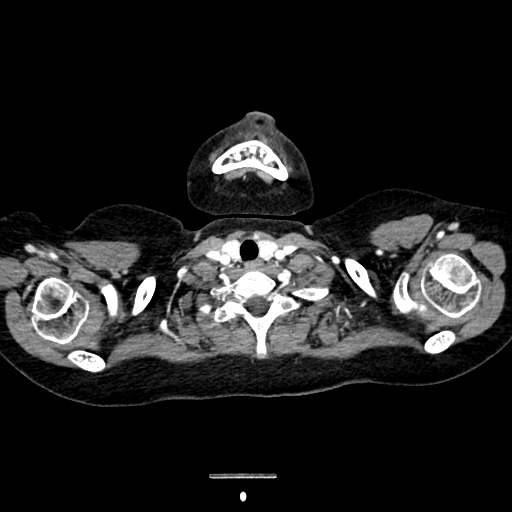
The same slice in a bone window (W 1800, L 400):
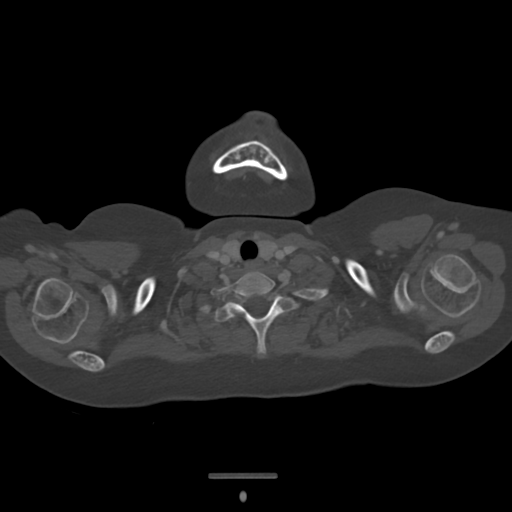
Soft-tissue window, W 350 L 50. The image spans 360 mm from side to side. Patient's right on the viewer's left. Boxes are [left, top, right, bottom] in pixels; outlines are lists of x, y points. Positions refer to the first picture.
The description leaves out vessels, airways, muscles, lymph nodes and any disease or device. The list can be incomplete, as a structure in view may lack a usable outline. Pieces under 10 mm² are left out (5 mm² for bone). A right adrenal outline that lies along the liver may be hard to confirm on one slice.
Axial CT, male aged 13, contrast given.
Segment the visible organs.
Spinal canal: outline 257,295 263,297 268,305 266,312 263,315 253,315 246,308 247,300
Esophagus: [243, 259, 263, 267]
Bones: outline 49,278 65,282 89,302 89,313 86,319 75,335 65,343 42,337 32,324 32,307 36,291 40,284; outline 78,350 98,356 104,363 103,367 98,370 92,371 76,364 70,359 69,356 73,352; outline 108,285 113,288 117,298 117,307 114,313 110,312 108,303 102,291 102,289; outline 147,278 152,278 155,282 153,293 143,309 135,313 133,310 136,293 141,283; [202, 306, 208, 311]; outline 251,140 263,143 275,154 287,171 287,176 284,179 278,179 256,167 239,167 223,173 215,173 213,171 212,167 221,155 234,146; outline 249,272 262,272 273,281 272,292 290,298 296,304 294,308 276,316 271,322 265,332 265,351 263,353 258,351 256,333 241,313 236,313 231,318 220,321 215,318 216,312 226,302 235,299 232,293 227,294 224,299 212,294 214,288 221,288 224,285 221,275 225,274 234,283 with a hole 253,295 262,295 272,303 267,313 261,318 256,318 249,314 242,305; [279, 271, 289, 283]; outline 309,288 324,288 327,292 324,296 318,299 307,299 296,294 296,292 298,291; outline 348,260 354,260 365,269 368,281 373,290 372,294 368,293 360,287 351,277 346,268 346,262; outline 405,272 408,275 406,283 407,294 410,299 415,303 415,306 406,311 402,311 397,306 394,300 394,290 400,276; outline 449,254 462,259 474,272 481,286 476,305 460,317 452,317 435,307 424,297 420,286 422,274; outline 444,331 450,332 453,335 453,340 444,349 440,351 428,351 425,348 427,341 436,334
Skin surface: outline 248,118 270,122 302,154 313,186 313,200 304,214 307,220 331,214 372,192 392,188 416,190 460,204 510,211 510,343 474,369 431,385 362,383 305,395 167,400 130,407 89,405 61,397 27,378 0,356 1,216 26,211 45,222 71,228 106,206 131,204 163,212 189,227 200,226 206,217 191,203 186,189 192,157 210,136